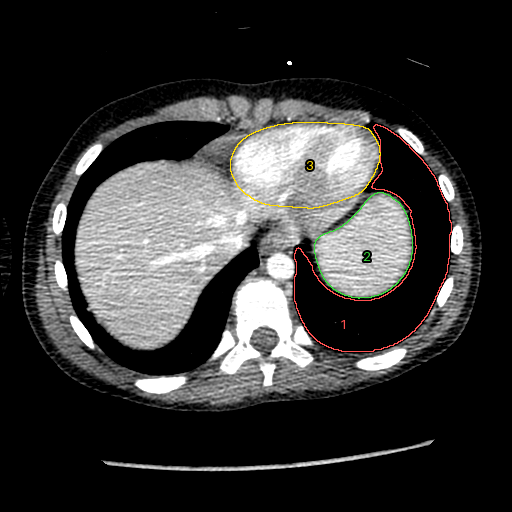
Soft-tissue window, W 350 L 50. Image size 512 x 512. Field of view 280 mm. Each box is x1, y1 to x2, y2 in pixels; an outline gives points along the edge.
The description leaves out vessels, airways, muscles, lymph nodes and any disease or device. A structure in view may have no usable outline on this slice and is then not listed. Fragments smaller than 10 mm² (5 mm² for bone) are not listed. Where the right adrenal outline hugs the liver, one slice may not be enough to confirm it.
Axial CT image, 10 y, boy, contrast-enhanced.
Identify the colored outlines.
1: left lung
2: spleen
3: heart
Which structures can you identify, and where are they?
The spinal canal is at x1=250 y1=327 x2=278 y2=352. Right lung: outline [163, 122, 220, 124, 225, 130, 183, 158, 152, 158, 120, 168, 90, 193, 78, 217, 72, 244, 72, 268, 84, 309, 122, 347, 133, 352, 154, 352, 169, 345, 182, 333, 203, 291, 234, 259, 251, 249, 258, 263, 233, 290, 223, 329, 210, 354, 198, 365, 184, 371, 148, 373, 111, 357, 78, 315, 72, 300, 72, 283, 64, 263, 62, 236, 74, 191, 98, 156, 122, 136]. The left lung is at outline [375, 124, 387, 128, 408, 144, 437, 181, 451, 222, 447, 272, 427, 315, 408, 336, 373, 351, 341, 351, 317, 341, 300, 318, 294, 301, 294, 253, 296, 248, 301, 249, 318, 279, 328, 289, 355, 300, 370, 300, 386, 294, 408, 273, 416, 247, 411, 211, 395, 194, 371, 187, 382, 170, 380, 140, 373, 128]. The heart is at outline [292, 122, 344, 123, 368, 128, 379, 145, 380, 155, 366, 187, 354, 196, 313, 208, 264, 204, 245, 194, 230, 171, 235, 147, 255, 131]. Esophagus: x1=265 y1=230 x2=286 y2=251. Liver: outline [151, 160, 178, 160, 202, 166, 257, 207, 285, 209, 288, 215, 270, 225, 256, 223, 249, 243, 202, 289, 187, 322, 172, 340, 154, 349, 137, 350, 121, 343, 93, 313, 79, 282, 74, 246, 81, 214, 97, 187, 119, 171]. Spleen: outline [377, 192, 390, 195, 404, 209, 412, 236, 411, 259, 403, 276, 387, 291, 371, 297, 351, 297, 336, 291, 325, 281, 315, 258, 314, 243, 320, 235, 345, 223]. Skeleton: x1=52 y1=204 x2=65 y2=233; x1=54 y1=262 x2=66 y2=288; x1=70 y1=317 x2=92 y2=347; outline [95, 145, 100, 146, 98, 154, 85, 170, 78, 174, 76, 172, 76, 167, 78, 163, 86, 152]; x1=137 y1=377 x2=184 y2=393; outline [249, 283, 264, 285, 268, 283, 282, 291, 291, 324, 290, 339, 293, 342, 295, 340, 294, 334, 301, 326, 309, 343, 299, 346, 310, 355, 312, 358, 310, 362, 301, 366, 283, 355, 274, 355, 272, 350, 280, 341, 278, 333, 267, 325, 260, 325, 249, 337, 249, 344, 259, 354, 245, 359, 233, 373, 221, 369, 224, 359, 233, 349, 229, 348, 216, 357, 215, 355, 226, 331, 230, 333, 234, 346, 239, 341, 236, 330, 237, 298]; x1=261 y1=364 x2=273 y2=385; outline [396, 349, 404, 350, 403, 356, 396, 363, 386, 368, 370, 370, 362, 368, 358, 365, 358, 362, 363, 359, 383, 355, 387, 352]; x1=399 y1=130 x2=422 y2=152; x1=437 y1=278 x2=452 y2=306; x1=439 y1=175 x2=453 y2=200; x1=451 y1=226 x2=463 y2=253. The outer skin contour is at outline [196, 78, 244, 83, 282, 78, 346, 80, 397, 99, 430, 126, 467, 180, 481, 233, 481, 269, 475, 302, 464, 329, 447, 349, 393, 379, 365, 389, 326, 399, 278, 401, 230, 411, 174, 411, 134, 403, 90, 389, 54, 363, 28, 322, 18, 283, 11, 277, 1, 280, 1, 231, 13, 238, 20, 235, 48, 170, 75, 130, 93, 112, 118, 98, 151, 86].